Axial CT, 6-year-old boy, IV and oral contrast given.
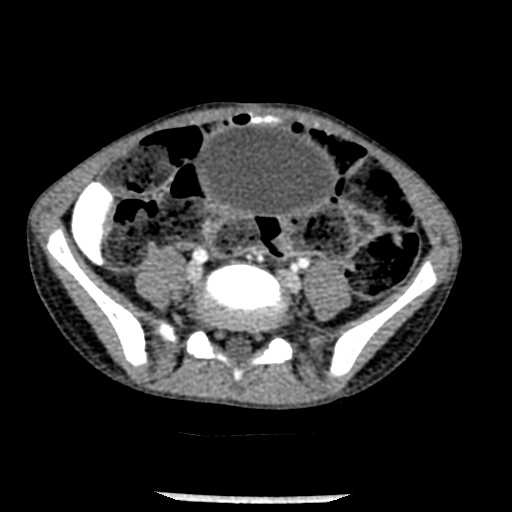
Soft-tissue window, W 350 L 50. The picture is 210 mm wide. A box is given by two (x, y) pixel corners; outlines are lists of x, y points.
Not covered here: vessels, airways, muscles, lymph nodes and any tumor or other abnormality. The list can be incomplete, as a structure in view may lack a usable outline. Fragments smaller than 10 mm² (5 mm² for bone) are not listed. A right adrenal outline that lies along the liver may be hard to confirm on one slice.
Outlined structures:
Large bowel: outline (210, 120) (221, 127) (205, 139) (197, 156) (195, 172) (200, 189) (215, 205) (243, 216) (272, 219) (299, 214) (325, 202) (336, 186) (337, 172) (329, 157) (306, 135) (285, 127) (286, 122) (293, 120) (331, 130) (368, 150) (401, 186) (417, 216) (422, 250) (409, 276) (387, 295) (365, 301) (351, 292) (337, 262) (311, 254) (273, 263) (259, 255) (224, 258) (206, 247) (166, 247) (158, 249) (133, 274) (126, 276) (109, 274) (93, 264) (78, 247) (70, 225) (74, 203) (88, 182) (120, 150) (143, 134)
Bladder: outline (253, 122) (274, 124) (299, 134) (326, 155) (334, 170) (335, 185) (323, 201) (295, 213) (268, 216) (232, 211) (216, 204) (208, 196) (198, 171) (206, 141) (221, 130)
Small bowel: (228, 112)-(281, 124)
Bone: outline (57, 230) (61, 231) (72, 257) (85, 275) (104, 294) (127, 310) (140, 325) (144, 339) (145, 361) (143, 363) (134, 365) (126, 358) (118, 334) (109, 318) (76, 278) (50, 253) (47, 245) (50, 236); (160, 324)-(174, 340); (187, 331)-(214, 358); outline (238, 264) (258, 268) (270, 275) (279, 289) (278, 305) (266, 305) (248, 310) (236, 309) (219, 303) (210, 294) (207, 289) (207, 282) (212, 273) (226, 266); (254, 338)-(291, 363); outline (427, 262) (430, 264) (435, 276) (433, 284) (402, 306) (370, 336) (351, 367) (345, 373) (340, 375) (334, 374) (331, 371) (331, 367) (338, 340) (352, 328) (371, 319) (394, 303) (414, 282)
Body surface (skin): outline (209, 102) (282, 102) (328, 114) (403, 160) (431, 186) (452, 214) (460, 234) (461, 258) (450, 293) (414, 352) (368, 389) (334, 404) (286, 411) (159, 398) (121, 385) (95, 369) (66, 341) (48, 314) (34, 285) (27, 253) (27, 222) (38, 197) (58, 178) (110, 142) (182, 110)